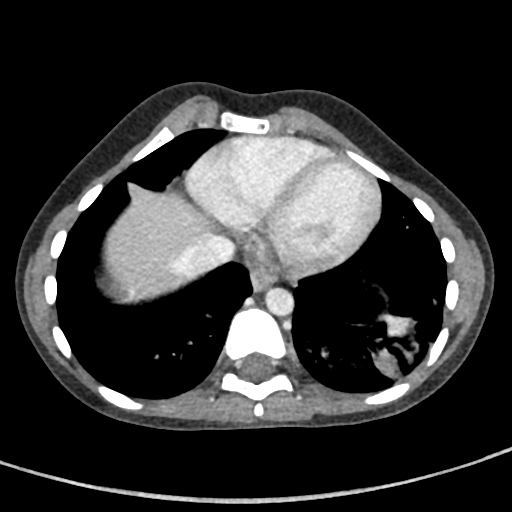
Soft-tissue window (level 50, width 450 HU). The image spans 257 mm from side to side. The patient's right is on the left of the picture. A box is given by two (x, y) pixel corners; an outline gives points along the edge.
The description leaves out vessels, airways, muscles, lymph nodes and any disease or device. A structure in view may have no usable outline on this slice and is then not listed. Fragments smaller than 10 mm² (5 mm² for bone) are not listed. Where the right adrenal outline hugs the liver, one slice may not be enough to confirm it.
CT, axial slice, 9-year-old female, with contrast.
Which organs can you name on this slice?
Vertebral canal, right lung, left lung, heart, esophagus and liver.
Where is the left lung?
Outline (381, 182) (392, 186) (415, 207) (431, 227) (439, 245) (445, 263) (445, 291) (441, 301) (437, 297) (431, 298) (429, 309) (441, 309) (441, 322) (433, 339) (421, 335) (418, 332) (420, 321) (416, 317) (411, 313) (404, 315) (393, 311) (396, 298) (389, 290) (388, 278) (382, 271) (367, 265) (349, 266) (347, 275) (336, 289) (335, 302) (352, 316) (364, 316) (374, 311) (364, 320) (338, 321) (363, 331) (364, 337) (372, 343) (365, 347) (367, 354) (360, 353) (358, 359) (345, 357) (341, 347) (311, 343) (312, 337) (303, 345) (313, 364) (316, 366) (322, 361) (331, 376) (336, 359) (340, 367) (346, 362) (351, 374) (357, 370) (364, 370) (367, 374) (372, 366) (389, 382) (380, 389) (347, 391) (323, 383) (300, 360) (292, 334) (296, 290) (303, 280) (344, 266) (368, 242) (384, 213).
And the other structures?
Vertebral canal: (237, 352)-(272, 382)
Right lung: outline (195, 130) (216, 130) (221, 135) (188, 165) (177, 167) (162, 187) (153, 189) (129, 179) (125, 181) (126, 201) (98, 232) (91, 248) (89, 278) (103, 305) (120, 316) (145, 317) (147, 321) (153, 315) (217, 284) (234, 266) (247, 273) (251, 292) (231, 314) (223, 344) (200, 381) (166, 397) (129, 395) (95, 377) (72, 350) (58, 314) (58, 261) (78, 219) (116, 177) (175, 138) with a hole (208, 308) (214, 315) (212, 320) (199, 314) with a hole (157, 349) (162, 356) (160, 369) (149, 359) with a hole (172, 349) (185, 354) (181, 362) (169, 354)
Heart: outline (240, 136) (289, 136) (315, 142) (338, 152) (369, 173) (379, 187) (380, 207) (377, 221) (366, 238) (339, 263) (293, 279) (284, 270) (267, 236) (258, 231) (230, 227) (208, 215) (186, 190) (185, 175) (213, 146)
Esophagus: (251, 267)-(276, 290)
Liver: outline (166, 193) (192, 204) (222, 233) (206, 231) (197, 235) (169, 261) (168, 269) (189, 282) (150, 297) (118, 300) (108, 288) (104, 255) (106, 237) (128, 209)
Bone: (44, 276)-(56, 303); (50, 230)-(66, 257); (52, 327)-(70, 357); (77, 184)-(101, 210); outline (100, 387) (105, 387) (122, 394) (132, 401) (140, 404) (141, 407) (138, 409) (120, 407) (107, 400) (100, 393); outline (165, 127) (173, 134) (173, 137) (143, 157) (134, 160) (133, 158) (136, 154); (221, 112)-(269, 134); outline (229, 373) (233, 374) (238, 379) (250, 382) (255, 385) (268, 381) (278, 375) (283, 375) (288, 379) (292, 388) (290, 391) (286, 389) (276, 390) (262, 399) (255, 400) (238, 391) (232, 391) (224, 389) (222, 387) (222, 380) (224, 376); (225, 309)-(285, 359); (254, 404)-(263, 415); outline (349, 151) (361, 156) (377, 166) (388, 176) (389, 180) (378, 177) (368, 171) (348, 155) (347, 153); outline (404, 383) (408, 384) (409, 386) (406, 391) (399, 397) (378, 404) (369, 404) (366, 402) (366, 399) (370, 396) (373, 396) (396, 385); (414, 198)-(434, 221); (427, 328)-(448, 365); (441, 238)-(454, 262); (446, 280)-(458, 309)
Body surface (skin): outline (186, 82) (207, 82) (245, 92) (314, 90) (335, 96) (366, 115) (470, 211) (489, 245) (494, 272) (493, 291) (475, 343) (458, 369) (437, 390) (394, 415) (348, 425) (174, 430) (137, 425) (100, 413) (75, 397) (52, 374) (28, 337) (16, 301) (16, 266) (26, 233) (65, 176) (126, 114) (154, 93)